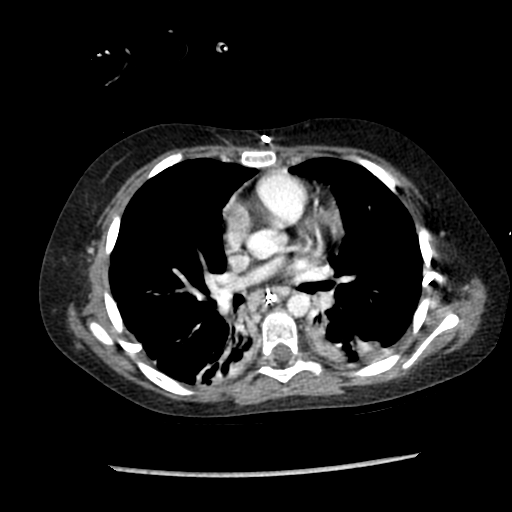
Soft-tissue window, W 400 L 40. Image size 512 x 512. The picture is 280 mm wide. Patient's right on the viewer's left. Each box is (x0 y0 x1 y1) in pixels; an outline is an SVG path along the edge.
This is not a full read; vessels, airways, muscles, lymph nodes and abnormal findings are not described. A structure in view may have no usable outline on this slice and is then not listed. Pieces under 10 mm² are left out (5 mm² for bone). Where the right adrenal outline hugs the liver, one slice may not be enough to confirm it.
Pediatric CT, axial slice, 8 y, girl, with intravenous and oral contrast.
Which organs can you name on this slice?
Spinal canal, right lung, left lung, heart, esophagus and right breast.
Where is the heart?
Outline M271 169L318 180L330 190L343 229L338 248L326 257L331 272L328 277L249 284L230 270L223 240L224 208L239 188Z.
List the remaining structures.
- Spinal canal: outline M280 343L285 344L291 351L292 355L288 361H274L270 357V352L273 347Z
- Right lung: outline M199 158L252 168L255 173L231 193L221 208L225 268L219 273L211 271L203 253L195 247L205 291L192 284L177 267L171 268L181 286L164 294L187 293L198 302H213L215 311L227 325V336L218 357L207 361L189 383L163 371L158 366V358L151 357L144 344L127 327L112 293L110 267L122 217L134 195L167 168Z with a hole M151 288L162 295L152 296L144 292Z with a hole M200 321V328L187 339L190 329Z
- Left lung: outline M314 158L351 162L372 174L399 200L411 217L421 255V291L404 332L390 345H383L377 339L365 340L355 334L348 342L352 357L345 349L343 339L333 341L326 334L330 323L326 312L336 303V287L356 278L354 273L337 275L330 264V260L339 253L346 234L340 208L328 183L291 170Z; (300 280 333 293)
- Esophagus: outline M265 287L283 288L285 290L284 300L275 307L268 309L260 308L255 302V293L258 290Z
- Right breast: outline M148 129H156L163 134L165 140L163 150L133 171L108 199L98 200L90 197L82 185L83 175L90 165L117 143Z
- Skeleton: (90 323 111 344); (105 218 119 251); outline M106 294L112 299L119 313L121 320V328L119 330H116L114 328L108 315L105 305Z; outline M140 364L148 366L165 375L181 388L187 390L189 393L178 394L164 389L146 376L142 371Z; (149 154 181 176); outline M244 152H272L275 156V160L272 164L264 166L247 165L242 162V154Z; outline M299 361L313 362L319 366V373L316 374L310 369H304L298 371L285 382H283L260 371V369L265 366L273 370H284L292 367Z; outline M276 312L284 313L295 325L297 347V351L295 353L291 350V348L288 345L280 341L271 349L268 355H266L263 352L262 325L268 315Z; outline M391 355L397 356L398 358L389 369L378 374L369 376H361L358 374L360 371L374 362L379 361L381 359H385Z; outline M360 160L371 162L385 171L396 182L393 185L392 190L378 176L364 166L360 162Z; outline M450 313L454 314L458 318V322L453 327L437 334L413 362L405 368L403 365L412 357L423 342Z; (414 300 428 332); (419 231 433 266)
- Outer skin contour: outline M325 117L368 120L409 137L443 170L492 238L510 271V298L495 343L477 365L439 385L372 405L198 418L170 416L146 409L95 379L60 351L46 331L40 312V270L50 235L66 200L98 156L123 138L160 124L262 129Z